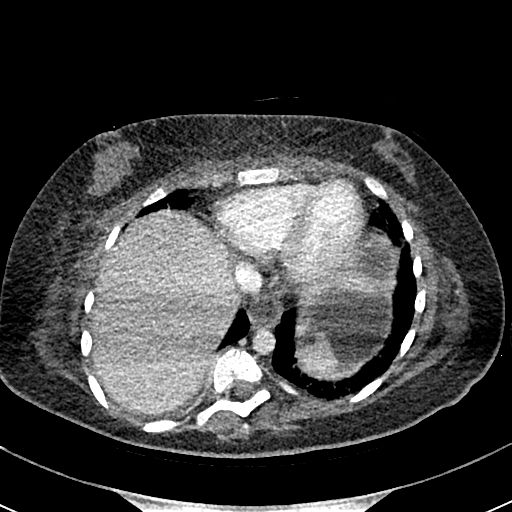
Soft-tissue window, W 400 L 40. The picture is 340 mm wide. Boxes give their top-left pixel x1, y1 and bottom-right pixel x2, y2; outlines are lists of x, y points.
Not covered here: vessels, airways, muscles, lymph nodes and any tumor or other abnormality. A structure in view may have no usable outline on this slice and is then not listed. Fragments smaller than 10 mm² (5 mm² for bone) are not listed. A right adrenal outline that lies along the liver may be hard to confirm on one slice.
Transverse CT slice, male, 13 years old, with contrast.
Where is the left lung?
Outline [404, 249, 408, 251, 411, 272, 415, 279, 413, 317, 397, 353, 381, 374, 355, 391, 328, 399, 310, 393, 275, 371, 272, 365, 272, 354, 276, 346, 275, 328, 282, 315, 289, 310, 295, 312, 294, 364, 308, 377, 335, 383, 352, 377, 377, 356, 391, 333, 394, 318, 393, 295]; outline [383, 210, 387, 210, 390, 212, 396, 218, 401, 228, 400, 235, 396, 243, 392, 241, 379, 223, 378, 219, 380, 213].
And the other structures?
- Liver: outline [165, 209, 181, 210, 195, 216, 220, 238, 229, 254, 231, 277, 240, 299, 233, 319, 209, 359, 203, 385, 196, 397, 175, 411, 146, 415, 122, 408, 102, 388, 94, 363, 93, 310, 100, 270, 112, 247, 135, 220]
- Right lung: outline [178, 190, 185, 191, 189, 199, 189, 203, 185, 207, 173, 207, 166, 203, 164, 207, 152, 211, 147, 211, 147, 209, 150, 206]; outline [240, 311, 243, 311, 247, 317, 249, 322, 249, 328, 242, 337, 231, 343, 224, 344, 223, 340]
- Heart: outline [339, 179, 349, 180, 355, 188, 363, 207, 363, 222, 342, 259, 327, 273, 310, 281, 298, 281, 279, 261, 261, 260, 246, 253, 225, 238, 216, 226, 214, 205, 228, 194, 255, 187, 323, 185]
- Spinal canal: x1=234 y1=383 x2=251 y2=398
- Esophagus: x1=248 y1=297 x2=278 y2=325
- Spleen: x1=296 y1=332 x2=336 y2=375
- Bones: x1=81 y1=331 x2=91 y2=355; x1=84 y1=292 x2=93 y2=311; outline [90, 376, 92, 376, 96, 380, 103, 392, 105, 401, 107, 403, 106, 407, 98, 401, 91, 390, 88, 381, 88, 378]; x1=105 y1=226 x2=119 y2=249; x1=144 y1=420 x2=175 y2=432; outline [261, 390, 267, 391, 269, 397, 255, 406, 247, 415, 242, 416, 230, 409, 218, 409, 210, 415, 202, 424, 200, 425, 198, 423, 199, 414, 212, 406, 218, 400, 227, 400, 231, 402, 242, 403, 249, 400]; x1=213 y1=350 x2=261 y2=392; x1=238 y1=169 x2=269 y2=183; outline [378, 379, 381, 380, 379, 385, 370, 394, 358, 401, 351, 401, 351, 399, 358, 394, 363, 388]; x1=366 y1=178 x2=385 y2=195; x1=400 y1=330 x2=414 y2=355; x1=402 y1=221 x2=413 y2=239; x1=413 y1=256 x2=421 y2=276; x1=415 y1=290 x2=425 y2=311
- Skin surface: outline [178, 114, 333, 116, 387, 126, 415, 140, 447, 173, 471, 207, 487, 235, 499, 267, 509, 334, 482, 377, 457, 402, 399, 433, 347, 447, 257, 459, 193, 457, 120, 443, 48, 413, 2, 384, 1, 274, 28, 208, 58, 167, 89, 139, 140, 120]